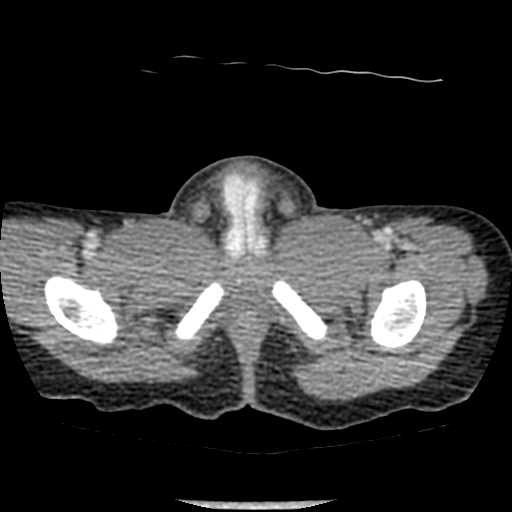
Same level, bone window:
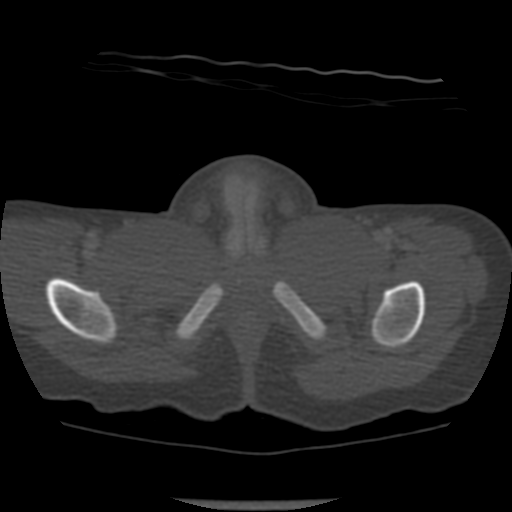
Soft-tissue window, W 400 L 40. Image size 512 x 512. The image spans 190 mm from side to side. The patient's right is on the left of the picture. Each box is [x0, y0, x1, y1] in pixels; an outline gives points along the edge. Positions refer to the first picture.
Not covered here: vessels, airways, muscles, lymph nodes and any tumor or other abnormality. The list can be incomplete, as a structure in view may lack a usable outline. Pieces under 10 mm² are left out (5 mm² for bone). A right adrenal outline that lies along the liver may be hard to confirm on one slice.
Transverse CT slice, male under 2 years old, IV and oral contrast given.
Outlined structures:
Rectum at outline 243,305 253,306 257,308 263,316 263,325 261,327 259,334 253,339 244,339 238,336 235,334 230,324 230,316 232,312 236,308. The upper right femur is at outline 55,277 63,278 86,290 99,293 101,299 109,308 116,326 115,335 111,340 95,341 85,338 70,331 56,319 45,294 47,281. Upper left femur at outline 410,280 416,280 424,289 425,311 421,325 415,335 405,344 398,346 382,345 374,340 371,333 372,319 382,299 382,292 386,288. The remaining bones are at outline 214,283 217,284 223,291 217,304 189,338 184,339 179,337 176,332 179,326 178,325 197,301 200,295; outline 279,281 283,281 286,283 300,299 319,317 324,324 326,330 321,337 314,338 308,335 301,328 293,315 274,296 274,285. Body surface (skin) at outline 235,156 254,156 276,162 296,174 320,199 335,206 431,204 461,207 489,220 510,237 511,271 507,299 510,307 479,379 464,398 436,411 402,412 353,427 321,430 254,411 212,418 167,408 109,411 53,397 36,384 1,310 1,305 5,305 0,282 1,210 23,202 135,212 156,210 199,170.